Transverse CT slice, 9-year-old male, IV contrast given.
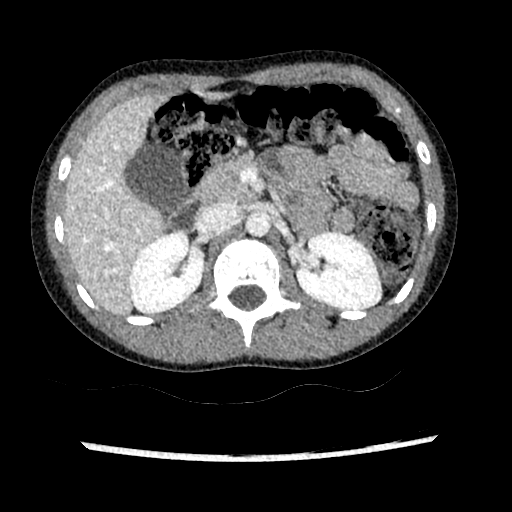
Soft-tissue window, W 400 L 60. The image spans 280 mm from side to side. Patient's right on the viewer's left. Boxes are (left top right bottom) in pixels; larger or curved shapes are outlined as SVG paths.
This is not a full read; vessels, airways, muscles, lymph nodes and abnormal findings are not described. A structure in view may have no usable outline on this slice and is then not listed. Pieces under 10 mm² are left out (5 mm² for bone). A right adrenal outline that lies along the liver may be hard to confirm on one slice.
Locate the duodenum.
Outline M193 195H198L204 204V206L195 216L193 230L187 233L169 229L166 226L167 218L176 211L188 198Z.
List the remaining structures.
Spinal canal: (231 284 264 309)
Liver: outline M162 90H182L165 97L147 115L141 141L124 162L120 178L135 199L161 216L164 231L143 244L132 258L126 276L132 310L128 314L117 315L103 308L88 292L70 258L64 221L68 175L80 144L100 117L129 98Z; (196 90 237 100)
Gallbladder: outline M146 144H157L168 148L176 155L181 164L185 181V196L182 202L167 214L160 213L140 200L126 186L122 178V172L128 160L140 147Z
Pancreas: (203 152 255 204)
Small intestine: outline M379 113L387 114L399 125L409 146L412 168L407 178L420 191L417 209L413 211L395 201L350 195L332 175L321 185L331 198L351 211V232L326 230L300 238L274 199L260 172L256 155L264 148L283 142L313 148L318 155L325 154L330 148L360 133Z
Large intestine: outline M318 81L349 83L367 89L376 101L377 112L358 133L325 148L250 136L205 176L199 190L192 192L187 190L184 166L177 152L148 138L150 113L174 94L190 91L205 100L222 101L254 85L296 86Z; outline M362 200L395 203L416 214L420 219L421 233L411 270L402 282L393 286L385 282L371 253L355 234L353 206Z
Right kidney: outline M169 233L186 235L189 244L203 251L201 279L196 288L176 306L147 314L140 311L131 298L128 285L130 269L135 258L147 244Z
Left kidney: outline M325 232L345 234L366 248L381 284L382 295L378 302L362 309H339L315 300L300 287L296 276L299 266L316 275L324 270L326 259L313 253L307 244L309 238Z
Skeleton: (54 216 64 242); (58 157 70 180); (77 284 96 307); (127 316 152 325); outline M240 240L260 242L272 251L278 261L280 273L278 289L283 292L281 296L300 305L296 309L290 307L282 311L277 310L270 316L258 319L253 325L249 346L244 341L240 324L233 318L226 317L221 310L210 306L217 297L214 281L216 260L226 246Z with a hole M250 283L260 286L267 296L255 309L244 311L234 306L227 295L235 286Z; (341 310 365 320); (394 278 413 303); (417 142 430 163); (427 203 436 231)
Outer skin contour: outline M314 49L352 54L376 65L412 96L443 140L455 177L457 223L447 269L428 303L409 324L385 342L357 357L318 369L230 367L208 371H168L119 357L85 336L61 312L46 290L36 264L30 227L32 194L40 164L68 117L106 77L138 62L156 59L237 60Z